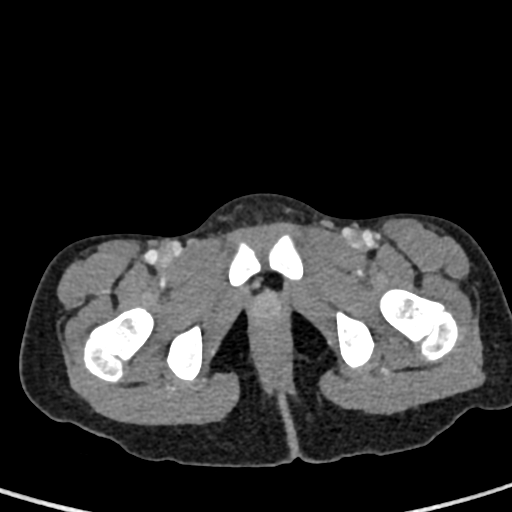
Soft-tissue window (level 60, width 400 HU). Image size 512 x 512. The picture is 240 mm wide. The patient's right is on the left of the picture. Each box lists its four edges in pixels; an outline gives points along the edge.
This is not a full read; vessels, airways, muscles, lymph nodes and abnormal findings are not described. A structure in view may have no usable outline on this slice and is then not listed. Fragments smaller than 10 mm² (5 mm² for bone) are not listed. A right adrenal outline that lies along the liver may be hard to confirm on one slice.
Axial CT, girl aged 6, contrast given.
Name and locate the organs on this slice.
Right proximal femur: outline (136, 308) (146, 310) (153, 320) (148, 337) (129, 358) (121, 363) (123, 373) (117, 381) (107, 381) (94, 375) (88, 370) (84, 362) (84, 346) (90, 333) (121, 313)
Left proximal femur: outline (391, 289) (406, 290) (444, 307) (457, 327) (456, 339) (448, 352) (435, 360) (426, 359) (421, 351) (421, 345) (427, 336) (424, 335) (419, 340) (413, 341) (383, 316) (379, 306) (380, 298)
Other bones: left=167, top=326, right=202, bottom=380; left=229, top=243, right=260, bottom=286; left=269, top=235, right=303, bottom=279; left=336, top=312, right=373, bottom=367
Outer skin contour: outline (255, 193) (288, 196) (322, 212) (347, 218) (399, 213) (430, 215) (452, 222) (467, 232) (484, 252) (510, 297) (510, 408) (468, 413) (426, 446) (404, 455) (236, 468) (195, 467) (142, 459) (105, 439) (51, 418) (30, 400) (19, 374) (22, 335) (38, 283) (60, 251) (84, 238) (104, 234) (180, 234) (197, 226) (231, 200)